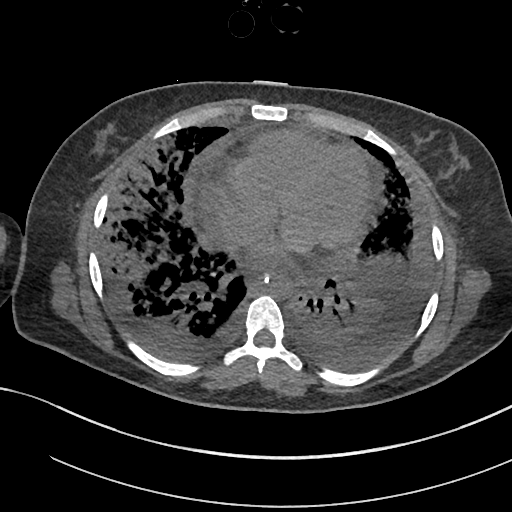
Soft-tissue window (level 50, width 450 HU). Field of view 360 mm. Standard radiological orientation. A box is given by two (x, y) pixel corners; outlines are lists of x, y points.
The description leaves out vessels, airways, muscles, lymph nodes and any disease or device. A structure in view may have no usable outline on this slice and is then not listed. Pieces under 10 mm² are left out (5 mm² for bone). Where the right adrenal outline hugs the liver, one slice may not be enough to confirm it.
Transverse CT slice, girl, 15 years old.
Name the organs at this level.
Vertebral canal, right lung, left lung, heart, esophagus, right breast and left breast.
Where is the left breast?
At (413, 129)-(437, 154); (436, 135)-(469, 181); area 7.3 cm².
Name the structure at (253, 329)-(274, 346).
Vertebral canal.
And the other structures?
Right lung: (176, 127)-(225, 150); (184, 152)-(190, 162); outline (235, 278) (241, 279) (243, 286) (245, 288) (245, 294) (212, 333) (207, 336) (201, 333) (197, 333) (195, 331) (195, 328) (200, 323) (199, 316) (201, 314) (205, 314) (207, 316) (206, 321) (208, 324) (212, 324) (214, 322) (216, 317) (216, 315) (212, 313) (214, 302) (216, 299) (222, 302) (226, 301) (228, 285); area 9.4 cm²
Left lung: outline (359, 140) (369, 142) (384, 150) (391, 157) (393, 162) (392, 168) (373, 155) (365, 147) (363, 147) (359, 143); outline (390, 210) (393, 214) (397, 212) (401, 215) (405, 214) (407, 216) (408, 220) (404, 230) (404, 233) (408, 235) (407, 238) (397, 247) (390, 245) (387, 237) (384, 237) (381, 240) (377, 248) (372, 248) (370, 246) (366, 248) (364, 247) (363, 244) (368, 235) (371, 234) (383, 221) (387, 219) (387, 212); outline (396, 174) (398, 174) (405, 183) (407, 189) (405, 194) (399, 195) (389, 189) (389, 185) (397, 179); area 7.8 cm²
Heart: outline (268, 121) (292, 122) (327, 130) (357, 144) (380, 163) (383, 185) (379, 210) (358, 245) (346, 257) (307, 265) (255, 265) (224, 249) (208, 250) (185, 223) (184, 181) (197, 156) (238, 128); area 115.4 cm²
Esophagus: (256, 268)-(275, 288); area 1.6 cm²
Right breast: (89, 120)-(124, 159); area 4.9 cm²
Bone: (89, 253)-(101, 296); (94, 195)-(107, 226); outline (130, 343) (135, 344) (146, 353) (163, 362) (189, 365) (195, 367) (196, 369) (184, 375) (163, 374) (142, 361) (130, 348); outline (209, 107) (221, 108) (222, 112) (213, 117) (210, 117) (202, 123) (194, 123) (186, 126) (185, 125) (179, 129) (155, 137) (157, 132) (172, 119) (181, 118) (183, 116) (192, 114) (198, 108) (207, 109); outline (263, 296) (268, 296) (273, 300) (279, 310) (283, 323) (281, 344) (301, 363) (300, 368) (297, 370) (277, 356) (268, 357) (264, 361) (260, 372) (257, 366) (259, 359) (248, 353) (239, 356) (230, 363) (227, 364) (225, 362) (227, 354) (241, 348) (246, 343) (248, 338) (248, 328) (246, 326) (248, 309) (255, 300) with a hole (264, 324) (269, 327) (275, 336) (276, 344) (273, 348) (258, 348) (252, 342) (254, 334); (252, 105)-(286, 120); outline (317, 114) (326, 116) (328, 118) (337, 119) (340, 121) (346, 121) (356, 125) (359, 128) (370, 130) (389, 145) (393, 149) (394, 153) (390, 153) (383, 147) (364, 139) (358, 135) (346, 133) (325, 125) (323, 126) (316, 124) (312, 120) (312, 118); (320, 370)-(377, 385); outline (434, 294) (437, 295) (437, 305) (433, 316) (423, 330) (417, 334) (422, 323) (422, 316) (424, 310) (430, 298); (432, 226)-(443, 258)
Body surface (skin): outline (254, 79) (286, 81) (289, 86) (333, 88) (386, 98) (450, 120) (473, 134) (491, 155) (510, 205) (510, 335) (476, 361) (430, 387) (370, 407) (324, 413) (238, 411) (184, 403) (103, 373) (22, 335) (10, 310) (0, 304) (0, 216) (4, 214) (18, 221) (24, 218) (46, 167) (62, 143) (97, 112) (125, 96) (184, 82) (228, 80) (240, 83)